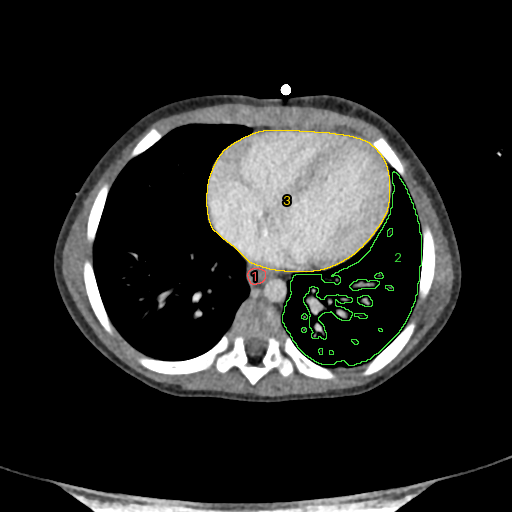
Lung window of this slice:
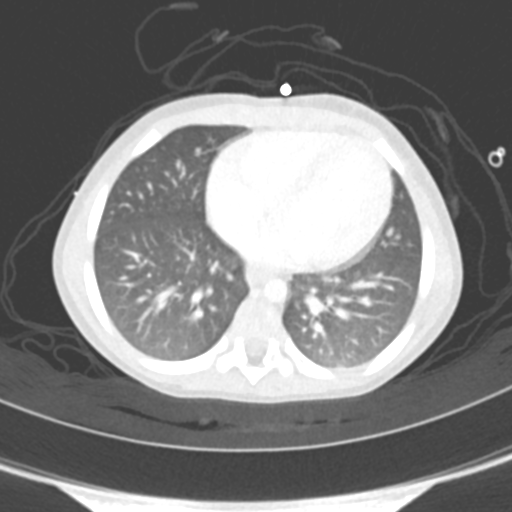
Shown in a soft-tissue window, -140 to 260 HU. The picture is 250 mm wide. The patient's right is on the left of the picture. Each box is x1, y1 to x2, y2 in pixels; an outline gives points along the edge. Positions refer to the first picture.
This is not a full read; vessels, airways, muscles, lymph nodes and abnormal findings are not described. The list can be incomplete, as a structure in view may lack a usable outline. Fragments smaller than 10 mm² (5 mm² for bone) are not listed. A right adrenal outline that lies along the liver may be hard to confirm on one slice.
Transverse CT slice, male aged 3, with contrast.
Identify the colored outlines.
1: esophagus
2: left lung
3: heart
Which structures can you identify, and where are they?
Right lung at outline [189, 123, 240, 124, 250, 129, 247, 135, 219, 154, 211, 168, 206, 189, 208, 221, 245, 261, 250, 289, 229, 329, 210, 349, 189, 359, 162, 360, 132, 347, 110, 321, 94, 274, 92, 247, 108, 192, 121, 169, 170, 130]. Heart at outline [263, 130, 349, 135, 369, 142, 381, 154, 389, 175, 387, 211, 374, 233, 354, 254, 320, 270, 269, 269, 249, 262, 212, 229, 206, 193, 217, 158, 234, 142]. Spinal canal: x1=244 y1=337 x2=266 y2=356. The esophagus is at x1=247 y1=268 x2=265 y2=284. Left lung: outline [393, 171, 407, 189, 421, 234, 421, 265, 415, 301, 399, 332, 370, 359, 354, 365, 343, 360, 334, 364, 318, 363, 297, 347, 282, 322, 284, 306, 291, 293, 290, 281, 295, 274, 321, 274, 325, 282, 337, 284, 340, 278, 331, 275, 357, 262, 370, 249, 390, 213] with a hole [358, 279, 379, 283, 374, 288, 353, 290, 349, 286] with a hole [312, 286, 318, 289, 316, 296, 320, 299, 337, 294, 352, 299, 343, 303, 335, 300, 336, 306, 352, 313, 348, 320, 338, 318, 331, 311, 318, 317, 326, 333, 324, 339, 311, 336, 310, 314, 303, 301] with a hole [363, 295, 372, 301, 370, 306, 357, 301]. Bones: outline [86, 265, 90, 266, 95, 279, 97, 290, 107, 318, 107, 328, 100, 322, 90, 303, 84, 281, 84, 268]; outline [104, 188, 106, 190, 106, 194, 103, 208, 95, 232, 90, 237, 88, 235, 88, 219, 98, 194]; x1=135 y1=131 x2=159 y2=152; outline [223, 338, 225, 338, 227, 341, 225, 348, 215, 356, 213, 361, 207, 367, 198, 371, 190, 373, 161, 373, 150, 369, 145, 366, 142, 362, 144, 360, 180, 362, 196, 358, 208, 352]; outline [239, 338, 243, 342, 246, 364, 248, 366, 258, 368, 262, 367, 270, 341, 274, 340, 277, 343, 280, 356, 291, 364, 291, 371, 285, 375, 281, 372, 279, 367, 272, 367, 255, 382, 251, 382, 237, 366, 231, 366, 225, 371, 221, 371, 216, 364, 218, 359, 228, 354, 233, 349, 235, 341]; outline [288, 340, 303, 356, 317, 366, 326, 370, 330, 374, 330, 376, 327, 378, 320, 378, 313, 377, 303, 373, 297, 367, 286, 350, 286, 342]; outline [409, 326, 412, 327, 411, 334, 399, 352, 381, 368, 369, 373, 367, 370, 372, 362]; x1=375 y1=139 x2=402 y2=171; x1=420 y1=232 x2=435 y2=293. The skin surface is at outline [214, 94, 261, 98, 322, 95, 356, 102, 384, 118, 411, 147, 431, 177, 457, 243, 461, 266, 459, 292, 451, 314, 433, 340, 402, 369, 376, 387, 344, 397, 297, 401, 236, 401, 172, 395, 147, 385, 111, 361, 88, 340, 68, 312, 56, 281, 54, 252, 66, 215, 92, 169, 110, 147, 146, 115, 173, 102].